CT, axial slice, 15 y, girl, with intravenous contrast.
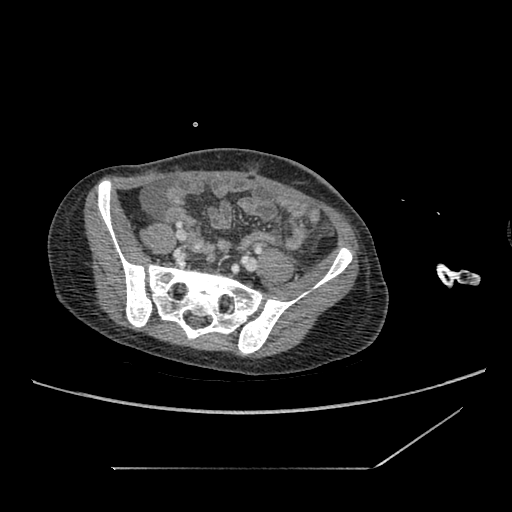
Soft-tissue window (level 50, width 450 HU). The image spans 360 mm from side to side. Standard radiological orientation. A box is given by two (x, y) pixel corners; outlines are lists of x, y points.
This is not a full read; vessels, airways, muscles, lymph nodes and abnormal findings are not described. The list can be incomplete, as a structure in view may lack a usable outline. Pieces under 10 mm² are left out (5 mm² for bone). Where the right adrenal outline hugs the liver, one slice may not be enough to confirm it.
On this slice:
Small intestine at outline (217, 176) (257, 180) (304, 196) (318, 207) (318, 223) (295, 250) (257, 239) (242, 251) (230, 249) (225, 253) (217, 249) (213, 261) (207, 261) (204, 253) (186, 245) (188, 231) (180, 219) (165, 220) (169, 209) (165, 192) (178, 177); 45.9 cm². The bones are at outline (103, 181) (108, 181) (110, 183) (110, 223) (119, 250) (127, 262) (134, 265) (140, 265) (144, 269) (144, 290) (146, 297) (151, 304) (151, 311) (146, 322) (138, 327) (130, 322) (126, 314) (127, 294) (124, 267) (98, 206) (98, 186); outline (150, 265) (226, 277) (247, 284) (262, 298) (257, 308) (232, 331) (212, 331) (189, 338) (177, 322) (170, 325) (159, 314) (150, 286) with a hole (177, 281) (183, 282) (189, 290) (180, 302) (165, 293) with a hole (223, 293) (235, 304) (236, 309) (232, 314) (221, 313) (217, 308) (218, 298) with a hole (196, 306) (202, 306) (212, 316) (213, 321) (205, 328) (193, 330) (183, 321) (181, 314) (186, 309); outline (297, 298) (298, 299) (289, 305) (280, 314) (264, 342) (259, 348) (252, 352) (244, 353) (238, 347) (242, 329) (246, 324) (253, 321) (261, 314) (266, 302) (269, 299) (275, 299) (281, 302) (289, 302); outline (342, 248) (345, 248) (350, 252) (352, 256) (350, 262) (338, 274) (317, 287) (314, 287) (330, 270) (334, 263) (334, 260). The skin surface is at outline (214, 148) (254, 150) (297, 162) (327, 181) (358, 214) (373, 241) (387, 289) (385, 318) (368, 346) (345, 359) (297, 373) (224, 373) (172, 361) (118, 343) (79, 320) (61, 303) (50, 273) (48, 235) (54, 215) (68, 192) (83, 178) (104, 168) (143, 164).